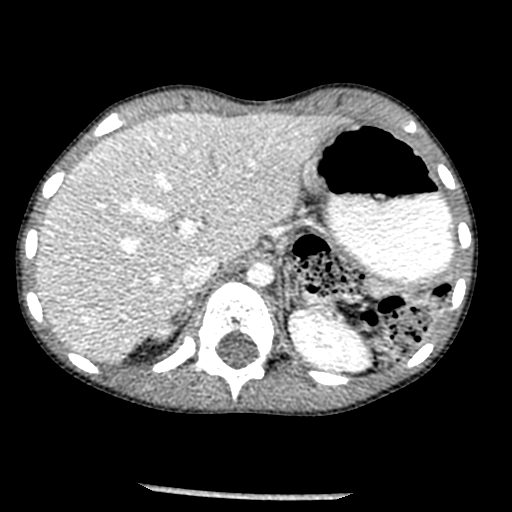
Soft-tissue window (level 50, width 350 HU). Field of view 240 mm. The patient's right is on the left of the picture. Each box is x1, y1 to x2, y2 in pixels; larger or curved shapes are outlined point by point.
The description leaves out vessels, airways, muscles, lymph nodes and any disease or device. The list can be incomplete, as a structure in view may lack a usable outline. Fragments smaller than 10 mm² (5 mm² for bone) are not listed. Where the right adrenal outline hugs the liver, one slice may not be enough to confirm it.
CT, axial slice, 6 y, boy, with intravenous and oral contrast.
Structures:
| Label | Position |
|---|---|
| Liver | outline [183, 112, 210, 113, 221, 117, 257, 113, 325, 114, 347, 116, 349, 119, 327, 133, 307, 155, 301, 171, 298, 202, 291, 211, 268, 225, 250, 248, 235, 257, 227, 259, 215, 254, 198, 254, 186, 261, 180, 276, 180, 284, 186, 293, 183, 304, 174, 314, 152, 326, 121, 358, 101, 361, 86, 357, 59, 339, 38, 296, 37, 248, 46, 212, 72, 170, 100, 141, 157, 116] |
| Right kidney | x1=153 y1=320 x2=175 y2=338 |
| Right adrenal gland | outline [196, 290, 197, 292, 191, 312, 184, 323, 178, 327, 177, 326, 179, 320, 174, 320, 173, 318, 184, 306, 190, 295] |
| Spinal canal | x1=218 y1=332 x2=257 y2=368 |
| Left adrenal gland | x1=281 y1=265 x2=302 y2=310 |
| Large intestine | outline [306, 228, 325, 232, 366, 273, 362, 288, 371, 298, 384, 298, 398, 289, 420, 290, 450, 278, 453, 280, 452, 292, 435, 323, 399, 362, 381, 371, 374, 369, 372, 349, 358, 327, 357, 314, 360, 310, 355, 305, 338, 300, 336, 307, 343, 315, 340, 319, 305, 302, 288, 259, 287, 247, 293, 236] |
| Left kidney | outline [297, 308, 318, 310, 351, 329, 367, 347, 370, 355, 369, 364, 358, 371, 344, 372, 320, 369, 305, 362, 295, 347, 288, 326, 288, 319] |
| Stomach | outline [364, 119, 386, 124, 405, 136, 428, 163, 445, 196, 454, 226, 455, 254, 448, 273, 431, 284, 402, 287, 383, 281, 364, 268, 330, 234, 321, 201, 307, 187, 305, 169, 318, 146, 339, 128] |
| Small intestine | x1=365 y1=275 x2=393 y2=297 |
| Skeleton | x1=25 y1=230 x2=37 y2=258; x1=26 y1=292 x2=42 y2=321; x1=43 y1=172 x2=64 y2=197; x1=68 y1=353 x2=97 y2=372; x1=94 y1=113 x2=122 y2=136; outline [186, 336, 189, 336, 193, 340, 195, 344, 194, 352, 181, 363, 167, 371, 154, 371, 154, 366, 172, 355, 183, 344]; outline [229, 282, 238, 282, 254, 290, 268, 309, 273, 326, 271, 346, 260, 365, 264, 372, 262, 377, 250, 378, 244, 382, 235, 398, 230, 385, 222, 376, 212, 375, 202, 368, 196, 369, 200, 349, 198, 332, 203, 325, 207, 303, 216, 290] with a hole [238, 328, 255, 342, 259, 357, 245, 367, 235, 370, 220, 359, 214, 346, 225, 333]; x1=309 y1=371 x2=347 y2=385; x1=404 y1=121 x2=416 y2=132; x1=407 y1=343 x2=433 y2=367; x1=438 y1=164 x2=455 y2=188; x1=451 y1=278 x2=465 y2=308; x1=458 y1=222 x2=471 y2=247 |
| Outer skin contour | outline [331, 83, 369, 86, 408, 106, 442, 145, 469, 197, 477, 229, 475, 284, 467, 313, 455, 338, 433, 367, 388, 395, 330, 415, 188, 414, 152, 409, 109, 395, 70, 375, 46, 354, 32, 335, 20, 309, 15, 273, 16, 240, 36, 185, 64, 148, 98, 114, 123, 98, 159, 86, 196, 85, 242, 98, 263, 100] |